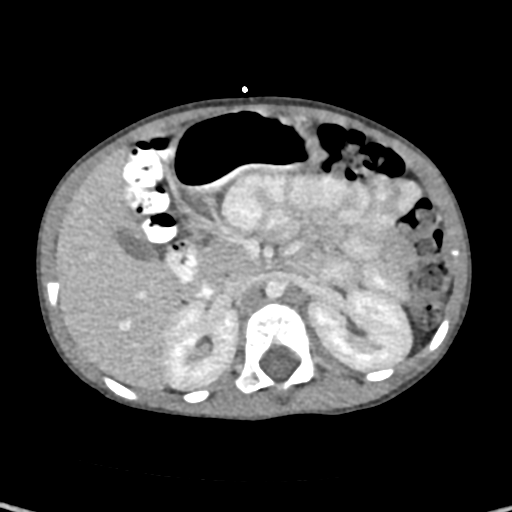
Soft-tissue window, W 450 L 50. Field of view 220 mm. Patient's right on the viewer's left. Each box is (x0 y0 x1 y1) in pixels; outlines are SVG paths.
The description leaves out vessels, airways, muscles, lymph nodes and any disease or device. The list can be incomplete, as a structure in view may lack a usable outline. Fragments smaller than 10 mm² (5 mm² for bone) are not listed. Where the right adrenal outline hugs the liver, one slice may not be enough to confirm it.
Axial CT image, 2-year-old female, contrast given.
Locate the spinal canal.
At (259 345 299 380).
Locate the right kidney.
Outline M195 300L203 301L208 308L216 305L237 311V346L229 367L220 378L196 389L181 391L169 386L164 380L161 337L170 320Z.
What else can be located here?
- Liver: outline M124 147L119 196L132 226L117 225L112 231L113 238L117 247L132 260L161 264L170 275L181 300L179 308L159 333L157 349L163 388L158 390L124 383L92 364L70 336L59 303L56 250L64 214L96 165Z
- Gallbladder: (115 227 156 260)
- Stomach: outline M237 108L275 112L299 123L312 141L314 155L310 165L300 170L248 169L213 193L189 195L180 192L171 173L172 150L179 134L198 119Z
- Pancreas: (201 234 260 284)
- Duodenum: outline M181 237L194 240L198 243L200 247L198 254L200 269L213 284L220 287L217 295L211 300H204L186 295L167 266L165 248L171 241Z
- Small intestine: outline M252 171L313 174L349 185H366L371 179L382 177L419 186L420 194L391 223L405 237L415 257L403 273L410 293L405 302L402 304L395 295L373 287L351 285L337 288L315 281L287 265L272 243L227 221L220 213L224 194L236 178Z
- Large intestine: outline M168 132H174L175 136L167 155L164 172L166 187L172 196L173 207L178 217L179 230L174 237L159 245L152 243L140 230L122 199L121 191L124 185L125 160L131 143Z; outline M317 120L355 126L391 145L404 156L417 179L413 181L373 175L364 182L350 183L338 177L317 173L314 169L317 151L311 130V123Z; outline M424 194L434 200L441 212L452 266L449 297L437 326L431 330H423L408 309L407 303L412 290L406 273L418 260L410 239L395 226L397 218Z
- Left kidney: outline M353 288L381 292L394 298L401 306L409 322L413 342L407 356L399 363L366 372L355 370L340 362L319 340L308 315V304L319 301L341 308L346 291Z
- Bones: (47 282 58 305); (104 378 136 399); (184 390 208 402); outline M268 304L287 306L300 317L308 338L313 375L307 381L293 383L284 388L283 385L300 365L301 358L288 346L273 340L258 360L260 369L273 384L246 393L236 385V380L241 375L246 359L247 323L252 314Z; (367 368 392 381); (429 320 448 350)
- Skin surface: outline M271 97L313 100L349 112L395 134L436 166L459 206L470 249L469 299L455 337L440 360L413 385L382 403L346 413L298 414L259 420L219 419L139 409L103 395L64 362L42 317L36 279V248L40 223L50 196L65 173L85 153L109 136L148 116L197 102Z